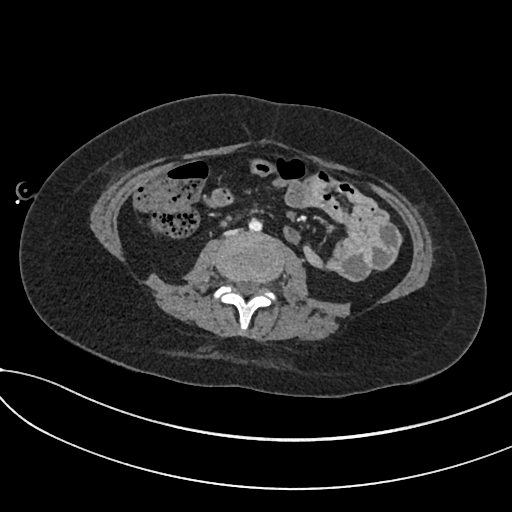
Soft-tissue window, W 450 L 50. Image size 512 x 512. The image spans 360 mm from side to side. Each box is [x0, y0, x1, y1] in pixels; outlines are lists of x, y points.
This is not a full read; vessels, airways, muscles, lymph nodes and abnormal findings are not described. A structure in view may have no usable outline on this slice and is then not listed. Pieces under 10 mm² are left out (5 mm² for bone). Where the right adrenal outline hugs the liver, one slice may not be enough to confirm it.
Transverse CT slice, boy, 12 years old, contrast given.
Anatomy:
[{"structure": "small intestine", "location": ["outline 218,187 227,188 232,193 235,200 229,205 211,208 203,201 210,196 215,188", "outline 277,156 285,159 298,156 309,174 315,174 318,169 325,170 335,180 348,180 365,196 374,199 389,214 389,221 402,237 394,262 384,270 374,268 366,280 358,283 335,271 321,270 310,264 304,255 304,244 327,261 335,244 348,236 347,230 343,223 318,207 287,205 284,201 287,187 271,184 278,177 276,172 264,177 249,168 253,158 272,162 with a hole 333,190 344,194 354,204 351,212 340,208 340,203 331,195"], "area": "about 41.3 cm² on this slice"},
{"structure": "large intestine", "location": ["outline 196,159 204,160 209,166 209,175 194,204 199,214 199,223 196,229 185,237 162,236 151,228 149,223 151,214 133,206 133,194 148,181 180,164", "[218, 215, 232, 229]", "outline 285,225 292,226 299,232 300,240 296,245 290,243 285,238 283,233 283,228"], "area": "about 21.8 cm² on this slice"},
{"structure": "skeleton", "location": ["outline 221,287 228,287 230,289 230,291 228,292 240,296 245,304 247,304 257,296 263,296 267,298 270,301 270,303 266,306 257,307 252,312 247,323 247,326 243,329 241,326 240,313 238,308 233,303 226,303 222,301 222,293 217,297 215,296 215,293"]},
{"structure": "outer skin contour", "location": ["outline 206,94 238,94 346,114 398,142 430,170 463,216 479,251 485,274 485,306 481,323 468,348 449,368 410,385 385,387 335,399 296,397 244,387 187,385 106,361 66,341 40,318 28,299 20,272 20,238 30,194 73,152 112,126 150,108"]}]